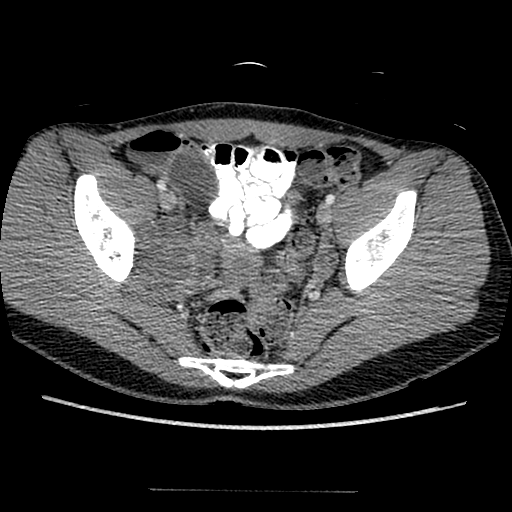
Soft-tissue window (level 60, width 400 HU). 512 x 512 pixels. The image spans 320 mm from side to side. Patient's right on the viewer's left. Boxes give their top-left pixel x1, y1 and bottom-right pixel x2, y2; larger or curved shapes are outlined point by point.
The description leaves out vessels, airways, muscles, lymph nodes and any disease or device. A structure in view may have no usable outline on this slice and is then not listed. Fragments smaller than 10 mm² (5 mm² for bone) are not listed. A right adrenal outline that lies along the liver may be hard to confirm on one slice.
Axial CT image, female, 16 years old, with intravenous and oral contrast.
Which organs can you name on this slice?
Large intestine, rectum and small intestine.
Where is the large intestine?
Outline [158, 129, 184, 136, 197, 146, 209, 161, 215, 175, 217, 190, 214, 198, 204, 208, 188, 204, 164, 178, 143, 171, 125, 159, 125, 150, 132, 140, 148, 131]; outline [296, 221, 305, 222, 311, 233, 309, 266, 294, 287, 295, 310, 290, 328, 281, 342, 270, 345, 257, 331, 252, 314, 242, 299, 235, 296, 209, 298, 207, 294, 218, 288, 240, 284, 259, 270, 276, 263, 290, 226]; x1=286 y1=187 x2=301 y2=207; outline [330, 144, 348, 144, 360, 152, 358, 165, 361, 178, 354, 186, 344, 189, 332, 185, 324, 188, 312, 188, 307, 186, 298, 176, 297, 165, 300, 153, 307, 149].
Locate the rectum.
Outline [228, 297, 237, 298, 246, 305, 253, 328, 265, 347, 261, 357, 249, 359, 238, 356, 214, 355, 200, 345, 195, 329, 198, 316, 209, 305].
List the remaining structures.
- Small intestine: outline [206, 142, 233, 142, 296, 151, 295, 171, 281, 199, 282, 205, 292, 210, 294, 218, 278, 242, 256, 247, 245, 230, 233, 235, 227, 230, 226, 223, 212, 217, 209, 207, 218, 195, 219, 183, 216, 170, 201, 145]
- Skeleton: outline [85, 174, 92, 175, 96, 179, 99, 196, 127, 224, 134, 237, 132, 266, 123, 281, 118, 282, 112, 279, 98, 267, 75, 224, 75, 186, 78, 178]; outline [182, 357, 202, 359, 242, 359, 252, 363, 261, 364, 265, 367, 268, 365, 284, 364, 292, 366, 293, 371, 288, 374, 278, 374, 264, 378, 245, 387, 236, 387, 234, 385, 228, 387, 220, 384, 209, 374, 199, 368, 181, 365, 179, 359] with a hole [262, 367, 270, 370, 256, 376, 254, 369] with a hole [220, 369, 235, 372, 248, 372, 250, 374, 244, 378, 233, 381, 222, 374, 219, 371]; outline [409, 190, 415, 192, 416, 197, 412, 232, 406, 246, 374, 282, 360, 291, 352, 289, 349, 287, 345, 272, 348, 248, 354, 240, 379, 223, 390, 212, 400, 192]
- Outer skin contour: outline [208, 102, 246, 102, 296, 108, 387, 136, 440, 144, 464, 158, 486, 182, 510, 232, 510, 297, 496, 337, 482, 349, 446, 369, 386, 395, 338, 407, 309, 410, 262, 409, 226, 402, 176, 405, 149, 401, 89, 381, 23, 345, 12, 331, 1, 298, 0, 229, 1, 213, 12, 178, 30, 138, 55, 124, 107, 124]